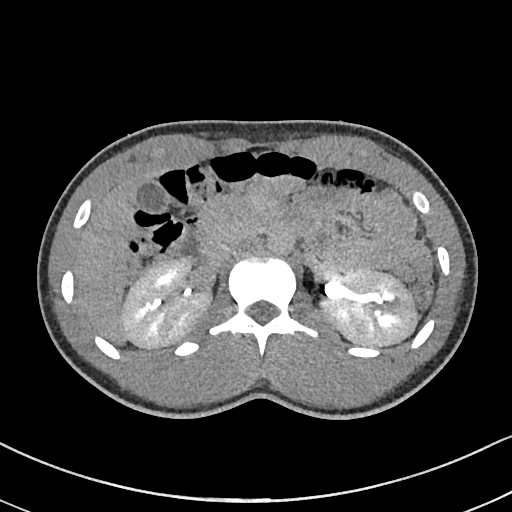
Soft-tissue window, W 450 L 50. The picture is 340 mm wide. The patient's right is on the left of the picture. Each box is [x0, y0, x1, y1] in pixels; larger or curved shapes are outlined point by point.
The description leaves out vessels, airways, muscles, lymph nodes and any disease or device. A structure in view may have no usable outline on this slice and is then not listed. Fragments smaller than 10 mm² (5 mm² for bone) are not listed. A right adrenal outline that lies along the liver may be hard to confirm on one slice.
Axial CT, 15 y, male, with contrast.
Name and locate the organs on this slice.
| Organ or tissue | Where |
|---|---|
| Spinal canal | [251, 301, 274, 323] |
| Liver | outline 148,172 157,173 139,182 131,199 132,230 125,239 120,264 122,293 119,323 125,342 117,346 102,337 80,310 74,283 76,257 82,232 101,200 119,184 |
| Gallbladder | [135, 182, 169, 212] |
| Pancreas | [200, 195, 250, 241] |
| Duodenum | [177, 216, 205, 265] |
| Small intestine | outline 287,176 323,188 354,191 359,195 370,195 387,188 395,191 416,214 415,237 429,249 431,276 407,283 387,269 339,271 331,260 320,258 304,240 293,236 284,227 253,234 248,203 242,195 233,193 230,186 256,177 273,180 |
| Large intestine | outline 137,207 153,214 169,211 183,222 184,235 176,246 173,258 148,267 126,287 123,282 122,264 126,241 134,231 132,213; outline 242,150 251,151 256,156 274,150 301,155 313,160 320,172 352,168 361,170 377,183 372,191 359,193 355,189 326,187 292,175 274,178 256,175 227,185 198,211 193,211 173,199 157,181 165,170 186,168 213,156; [412, 279, 434, 311] |
| Right kidney | outline 178,259 188,259 192,263 189,276 180,286 180,293 191,295 208,290 212,296 210,305 195,327 179,341 156,349 137,347 128,340 122,328 125,298 132,285 147,270 |
| Left kidney | outline 360,270 390,274 411,295 417,324 405,339 386,346 360,345 344,337 324,314 320,307 321,301 346,299 359,304 384,303 383,297 377,291 357,293 340,282 344,276 |
| Skeleton | [61, 271, 73, 302]; outline 87,200 90,203 88,218 79,227 75,227 73,224 76,214 80,206; outline 96,337 100,337 112,345 118,352 119,357 115,359 104,353 96,344; [175, 341, 198, 356]; outline 253,257 277,258 290,267 295,278 295,290 287,304 287,313 298,323 314,330 316,336 300,330 295,330 292,334 272,332 266,338 261,354 258,341 252,333 232,333 230,330 220,331 214,335 210,333 211,328 227,321 238,312 238,304 229,289 229,275 238,262 with a hole 260,299 273,303 281,310 277,317 264,326 244,313 248,305; [349, 347, 378, 357]; outline 430,320 433,321 433,328 430,334 420,345 416,348 413,348 411,345 415,337; [413, 192, 429, 213]; [437, 247, 449, 274] |
| Outer skin contour | outline 184,120 350,122 394,137 427,163 462,211 477,255 477,289 467,329 452,356 428,382 388,409 351,419 315,417 265,399 248,401 211,415 178,419 138,411 116,401 69,364 48,333 38,300 38,254 50,215 73,177 106,146 143,128 |